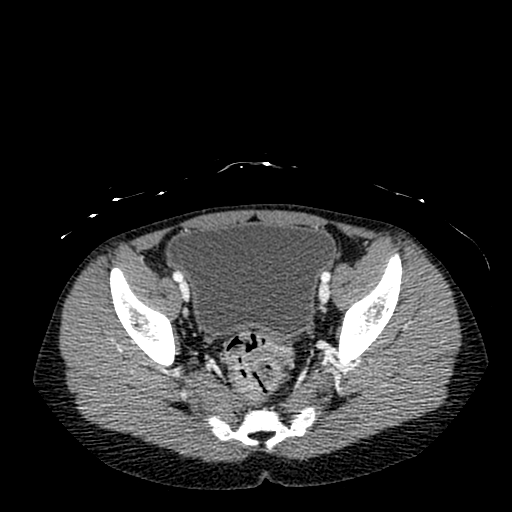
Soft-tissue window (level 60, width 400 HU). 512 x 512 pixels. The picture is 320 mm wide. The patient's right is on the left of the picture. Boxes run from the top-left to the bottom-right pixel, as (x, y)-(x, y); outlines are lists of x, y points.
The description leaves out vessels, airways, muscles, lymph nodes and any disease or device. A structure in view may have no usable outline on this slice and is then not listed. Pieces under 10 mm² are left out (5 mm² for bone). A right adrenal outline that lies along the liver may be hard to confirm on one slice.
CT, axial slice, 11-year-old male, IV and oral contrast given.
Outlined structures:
- Bladder: outline (248, 223) (310, 228) (327, 233) (333, 240) (334, 259) (315, 284) (311, 325) (290, 339) (255, 328) (208, 337) (198, 325) (187, 275) (167, 262) (168, 244) (179, 234)
- Rectum: outline (248, 331) (258, 332) (289, 344) (294, 353) (293, 368) (286, 383) (271, 396) (255, 404) (245, 403) (240, 399) (221, 360) (224, 343) (231, 337)
- Bone: outline (114, 268) (118, 268) (122, 272) (129, 288) (143, 304) (163, 314) (169, 320) (175, 350) (173, 361) (169, 365) (162, 365) (154, 361) (132, 341) (119, 320) (110, 289) (110, 273); outline (306, 408) (313, 409) (314, 419) (311, 424) (305, 428) (304, 433) (302, 435) (287, 436) (270, 448) (267, 446) (266, 442) (276, 434) (274, 430) (259, 429) (250, 431) (247, 436) (257, 443) (245, 444) (235, 438) (226, 440) (220, 439) (213, 432) (213, 426) (209, 423) (210, 418) (218, 417) (219, 420) (227, 424) (229, 428) (235, 432) (243, 424) (248, 414) (253, 411) (265, 410) (273, 412) (277, 416) (277, 420) (289, 429) (293, 420); outline (396, 254) (400, 260) (402, 273) (400, 290) (392, 315) (367, 349) (355, 359) (344, 361) (339, 352) (339, 337) (345, 314) (353, 304) (375, 288) (389, 259)
- Body surface (skin): outline (267, 202) (301, 204) (372, 218) (393, 224) (416, 238) (445, 267) (473, 313) (486, 354) (479, 379) (457, 412) (423, 448) (403, 461) (350, 481) (312, 487) (264, 484) (238, 490) (195, 490) (152, 483) (116, 469) (64, 424) (40, 392) (34, 378) (41, 343) (66, 282) (97, 246) (127, 230) (203, 208)